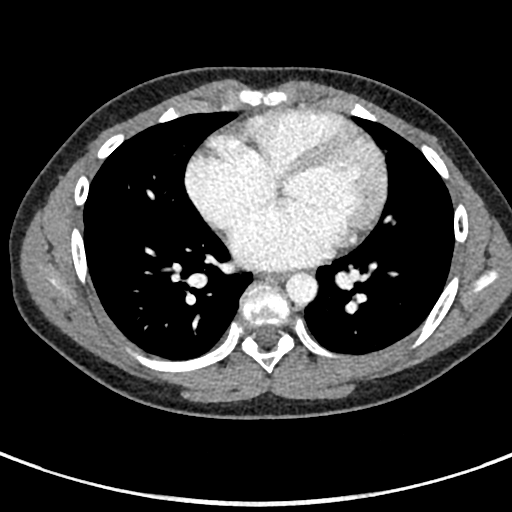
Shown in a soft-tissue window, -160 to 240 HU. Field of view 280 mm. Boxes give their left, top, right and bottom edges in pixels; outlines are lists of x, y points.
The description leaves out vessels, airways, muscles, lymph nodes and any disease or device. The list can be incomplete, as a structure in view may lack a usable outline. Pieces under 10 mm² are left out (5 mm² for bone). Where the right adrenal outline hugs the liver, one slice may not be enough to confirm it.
Axial CT, boy, 13 years old, contrast given.
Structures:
Right lung: outline (217, 112) (228, 112) (233, 118) (208, 133) (191, 152) (183, 168) (183, 192) (193, 213) (227, 251) (228, 257) (224, 261) (206, 252) (203, 263) (214, 266) (232, 279) (243, 274) (249, 274) (251, 278) (239, 294) (237, 308) (217, 340) (194, 357) (173, 359) (147, 351) (133, 341) (102, 304) (86, 258) (84, 208) (94, 177) (120, 145) (153, 126) (191, 114) with a hole (147, 187) (156, 195) (154, 202) (145, 194) with a hole (145, 244) (156, 251) (156, 258) (143, 252) with a hole (172, 261) (178, 261) (186, 274) (206, 268) (210, 280) (205, 288) (193, 291) (198, 298) (193, 306) (183, 301) (184, 284) (173, 284) (166, 274) (147, 276) (143, 273) (145, 269) (154, 271) with a hole (197, 311) (202, 318) (195, 336) (190, 324); area 71.8 cm²
Heart: outline (280, 107) (334, 111) (357, 124) (383, 157) (385, 200) (370, 231) (340, 257) (306, 269) (252, 269) (235, 260) (199, 212) (186, 189) (185, 175) (193, 154) (213, 133) (244, 114); area 77.0 cm²
Vertebral canal: outline (263, 325) (273, 326) (277, 328) (279, 332) (279, 338) (277, 343) (274, 345) (261, 346) (256, 342) (254, 338) (254, 332) (256, 328)
Esophagus: left=254, top=271, right=289, bottom=284
Left lung: outline (358, 119) (380, 124) (400, 136) (417, 149) (438, 174) (453, 210) (453, 249) (443, 287) (421, 322) (383, 347) (353, 353) (325, 347) (310, 330) (305, 310) (320, 291) (317, 275) (320, 267) (330, 266) (347, 256) (380, 223) (394, 226) (397, 222) (391, 213) (383, 214) (390, 185) (386, 159) (388, 150) (357, 122) with a hole (374, 259) (378, 267) (372, 276) (365, 282) (358, 282) (349, 292) (340, 290) (333, 283) (333, 275) (348, 263) (364, 270) with a hole (390, 269) (399, 275) (388, 277) (386, 272) with a hole (356, 291) (366, 293) (368, 300) (350, 315) (343, 306); area 51.3 cm²
Bone: outline (74, 230) (77, 230) (83, 243) (86, 266) (85, 276) (83, 280) (80, 279) (76, 272) (72, 257) (71, 238); left=74, top=177, right=88, bottom=204; left=98, top=135, right=123, bottom=157; outline (232, 324) (235, 324) (241, 329) (233, 348) (224, 357) (208, 365) (188, 371) (162, 371) (145, 365) (137, 357) (141, 356) (148, 360) (154, 360) (159, 362) (185, 362) (200, 358) (216, 350) (225, 342) (229, 335); left=160, top=108, right=177, bottom=121; outline (243, 91) (259, 92) (263, 97) (272, 92) (282, 92) (285, 95) (285, 99) (271, 105) (265, 103) (264, 99) (261, 97) (259, 102) (253, 105) (251, 103) (243, 101) (240, 98) (240, 94); outline (285, 334) (292, 339) (293, 346) (284, 353) (273, 365) (271, 371) (268, 371) (263, 367) (242, 347) (242, 343) (244, 340) (249, 337) (255, 342) (257, 345) (257, 350) (260, 353) (267, 354) (274, 352) (278, 347) (278, 342); outline (267, 292) (279, 295) (286, 303) (288, 311) (280, 323) (254, 323) (244, 315) (243, 308) (246, 302) (249, 300) (253, 300) (261, 294); outline (298, 320) (301, 321) (303, 328) (309, 338) (329, 355) (317, 353) (305, 345) (296, 330) (296, 323); left=352, top=104, right=374, bottom=119; outline (455, 278) (457, 279) (457, 289) (449, 308) (433, 331) (422, 342) (416, 344) (416, 341) (420, 336) (422, 329) (432, 309) (444, 290); outline (424, 146) (432, 149) (443, 162) (447, 170) (446, 177) (444, 177) (428, 160) (422, 150); outline (460, 205) (464, 208) (467, 215) (467, 234) (462, 241) (459, 241) (456, 238) (454, 232) (454, 216) (456, 210); left=476, top=272, right=495, bottom=289
Body surface (skin): outline (202, 66) (311, 66) (341, 70) (386, 84) (438, 114) (461, 137) (510, 199) (510, 323) (466, 359) (412, 393) (358, 411) (299, 419) (210, 419) (143, 405) (101, 385) (45, 343) (20, 314) (10, 279) (10, 233) (24, 195) (66, 139) (103, 104) (157, 76)